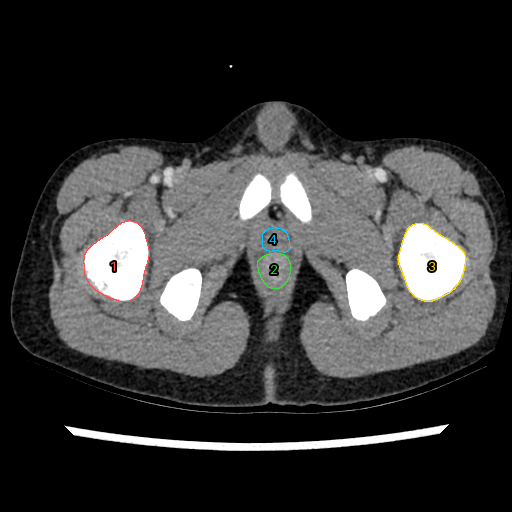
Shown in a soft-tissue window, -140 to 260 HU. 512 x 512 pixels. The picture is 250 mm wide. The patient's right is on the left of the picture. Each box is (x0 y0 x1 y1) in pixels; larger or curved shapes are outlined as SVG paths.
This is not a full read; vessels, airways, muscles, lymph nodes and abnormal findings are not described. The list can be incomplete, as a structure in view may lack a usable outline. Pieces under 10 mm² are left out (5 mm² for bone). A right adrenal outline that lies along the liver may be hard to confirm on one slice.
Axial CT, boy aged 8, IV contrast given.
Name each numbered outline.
1: right proximal femur
2: rectum
3: left proximal femur
4: prostate
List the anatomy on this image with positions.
The rectum is at (257 253 290 288); 2.3 cm². The prostate is at (262 227 289 252); 1.4 cm². Right proximal femur at outline M127 220L137 222L142 227L149 256L139 293L129 301H118L103 295L89 284L84 275L83 259L86 250L93 243Z; 9.5 cm². The left proximal femur is at outline M415 223L426 224L447 238L464 252L466 258L463 274L455 288L432 301L418 299L409 291L398 264L397 259L404 234L407 228Z; 9.3 cm². Other bones at (160 268 202 320); (239 174 271 219); (280 174 311 222); (346 269 386 320). Skin surface: outline M264 102H287L300 106L348 138H425L446 142L470 153L489 170L510 211L511 239L510 301L490 350L461 371L382 399L341 406L249 408L194 406L131 393L88 379L30 353L19 341L12 325V288L32 214L58 166L79 149L104 140H199L246 109Z.